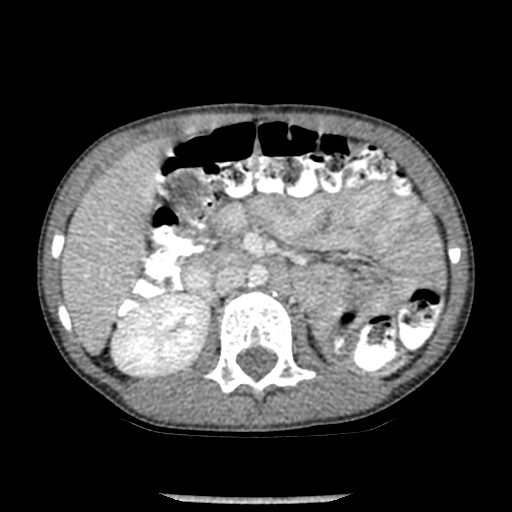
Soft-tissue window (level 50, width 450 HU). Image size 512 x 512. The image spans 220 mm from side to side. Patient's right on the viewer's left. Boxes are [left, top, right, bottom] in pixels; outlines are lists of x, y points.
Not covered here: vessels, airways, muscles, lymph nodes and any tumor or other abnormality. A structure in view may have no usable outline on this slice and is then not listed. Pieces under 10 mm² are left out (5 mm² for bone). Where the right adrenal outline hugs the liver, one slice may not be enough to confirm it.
Axial CT, boy, 5 years old, IV and oral contrast given.
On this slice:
| Organ or tissue | Where |
|---|---|
| Vertebral canal | [238, 345, 275, 377] |
| Liver | outline 157,136 169,136 170,141 157,167 147,214 143,262 113,314 102,347 91,354 74,328 62,287 62,260 68,226 81,199 106,167 132,146 |
| Gallbladder | [164, 172, 208, 212] |
| Duodenum | outline 228,249 244,253 247,260 242,263 231,263 225,265 215,272 211,279 211,286 214,290 216,301 210,303 201,295 188,290 184,281 185,266 191,260 199,256 210,252 |
| Small bowel | outline 382,181 386,181 400,199 417,194 431,210 445,251 447,285 442,289 416,284 408,290 402,302 389,311 375,312 363,318 346,318 330,331 326,355 314,339 306,311 292,289 290,265 324,260 355,272 366,282 373,282 381,276 380,263 354,250 292,249 261,229 245,231 239,244 218,248 212,217 218,208 256,194 303,200 321,192 333,195 |
| Large bowel | outline 254,119 284,120 373,143 402,166 413,183 413,189 409,195 401,197 384,179 366,181 335,193 320,188 309,195 295,197 287,193 256,191 238,199 228,199 210,215 209,226 216,237 216,245 192,255 181,268 184,288 150,297 118,318 117,313 146,262 155,198 162,196 177,211 193,214 210,193 208,183 192,171 158,174 168,149 182,136; outline 418,286 440,290 445,299 433,331 402,366 379,376 331,357 330,339 340,326 348,320 362,322 374,315 393,312 |
| Right kidney | outline 173,293 196,296 209,306 209,327 201,351 191,364 174,371 149,376 125,373 114,363 111,354 112,339 120,323 136,308 |
| Bone | [52, 235, 64, 257]; [58, 306, 70, 329]; outline 251,292 268,295 282,306 290,318 292,359 300,369 312,371 314,377 302,379 294,385 279,386 271,383 260,389 258,383 275,366 278,356 258,339 237,353 235,358 252,385 241,383 225,392 214,379 206,377 215,369 221,355 220,326 226,306 233,299; [449, 248, 460, 263] |
| Body surface (skin) | outline 210,104 320,105 367,114 411,135 447,177 462,208 473,249 474,288 469,316 456,346 444,363 417,388 386,409 346,423 287,431 240,433 159,427 138,420 111,403 76,374 56,347 40,306 36,262 42,223 61,179 84,150 111,130 160,112 |